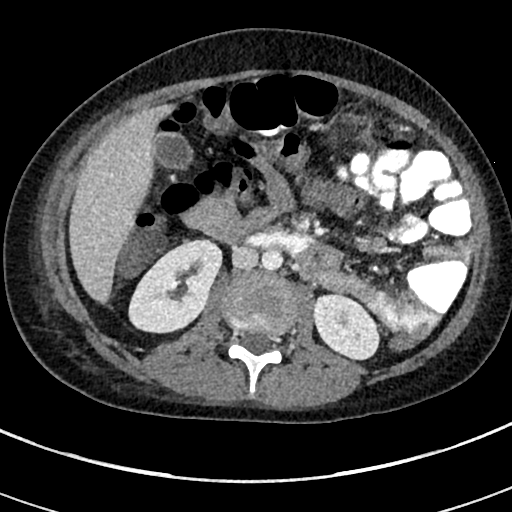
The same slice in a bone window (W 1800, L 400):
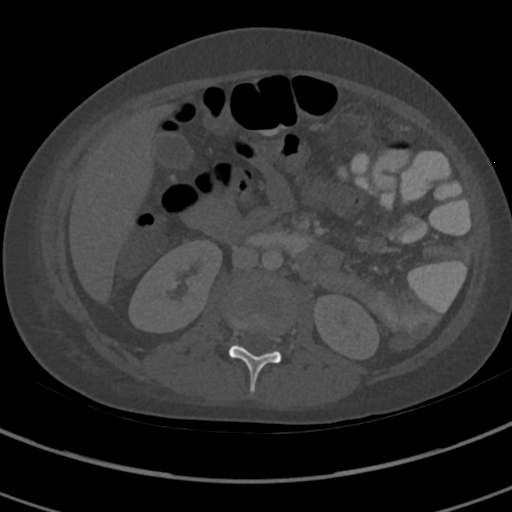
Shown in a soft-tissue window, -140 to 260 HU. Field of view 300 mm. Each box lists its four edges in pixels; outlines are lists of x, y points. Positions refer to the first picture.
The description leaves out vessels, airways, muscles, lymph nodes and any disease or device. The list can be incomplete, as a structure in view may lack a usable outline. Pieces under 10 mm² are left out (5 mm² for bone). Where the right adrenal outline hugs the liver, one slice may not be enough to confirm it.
Transverse CT slice, boy aged 7, contrast given.
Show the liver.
Outline (169, 102) (176, 102) (177, 106) (151, 131) (152, 176) (117, 251) (108, 301) (104, 305) (98, 304) (83, 290) (70, 258) (68, 217) (76, 184) (88, 158) (114, 126) (133, 114).
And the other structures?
Spinal canal: left=243, top=332, right=270, bottom=353
Gallbladder: left=153, top=132, right=192, bottom=169
Stomach: left=331, top=102, right=416, bottom=143
Duodenum: left=245, top=227, right=314, bottom=255
Small intestine: outline (240, 135) (250, 139) (260, 155) (286, 179) (298, 208) (283, 212) (272, 223) (246, 233) (238, 243) (228, 245) (197, 229) (184, 226) (180, 216) (213, 197) (223, 197) (232, 202) (242, 217) (253, 208) (269, 201) (260, 171) (231, 150) (232, 138); outline (273, 73) (308, 74) (329, 80) (339, 90) (339, 101) (334, 110) (322, 119) (303, 119) (294, 127) (270, 136) (246, 133) (229, 116) (230, 86) (239, 80); outline (397, 139) (410, 141) (417, 150) (439, 150) (446, 154) (463, 186) (473, 227) (472, 256) (467, 276) (440, 322) (424, 339) (409, 331) (389, 332) (352, 294) (323, 289) (310, 283) (302, 277) (295, 264) (298, 258) (313, 249) (317, 241) (322, 241) (344, 253) (341, 271) (345, 276) (389, 294) (399, 292) (407, 284) (407, 270) (424, 260) (421, 249) (426, 237) (415, 243) (403, 244) (377, 232) (373, 227) (377, 214) (374, 199) (364, 190) (336, 176) (339, 163) (354, 151)
Large intestine: outline (221, 159) (240, 162) (253, 170) (256, 179) (252, 203) (243, 205) (224, 195) (213, 195) (169, 218) (169, 248) (133, 279) (120, 278) (116, 270) (120, 249) (139, 211) (145, 206) (153, 207) (159, 192) (167, 184) (190, 178) (202, 167); outline (211, 84) (222, 84) (226, 88) (226, 115) (232, 129) (230, 134) (217, 134) (206, 130) (202, 126) (199, 117) (181, 132) (165, 130) (158, 127) (158, 124) (173, 113) (187, 98); outline (285, 131) (296, 132) (308, 142) (310, 156) (304, 167) (309, 172) (347, 184) (368, 196) (367, 203) (353, 219) (315, 211) (305, 206) (293, 175) (279, 170) (262, 154) (260, 144); left=387, top=333, right=419, bottom=352
Right kidney: outline (195, 239) (211, 240) (222, 252) (222, 262) (203, 309) (191, 322) (175, 331) (150, 333) (136, 328) (128, 318) (127, 308) (137, 284) (164, 254)
Left kidney: outline (324, 294) (346, 296) (361, 305) (370, 315) (379, 334) (378, 346) (370, 357) (363, 360) (352, 359) (335, 351) (322, 339) (315, 325) (314, 306) (317, 298)
Bones: outline (234, 344) (243, 347) (255, 356) (260, 356) (262, 354) (272, 352) (275, 350) (277, 350) (281, 355) (281, 359) (278, 363) (268, 362) (258, 372) (253, 392) (250, 391) (250, 371) (248, 367) (241, 359) (237, 357) (232, 358) (228, 353) (230, 347)
Skin surface: outline (242, 28) (287, 28) (332, 34) (365, 44) (394, 58) (422, 77) (452, 106) (483, 149) (510, 202) (511, 314) (510, 322) (487, 359) (453, 389) (396, 411) (329, 423) (278, 424) (163, 417) (118, 409) (76, 391) (53, 376) (21, 338) (1, 285) (1, 231) (16, 186) (34, 154) (81, 103) (124, 72) (190, 40)